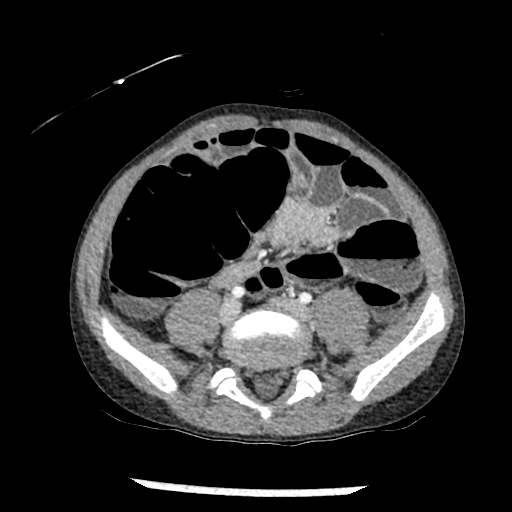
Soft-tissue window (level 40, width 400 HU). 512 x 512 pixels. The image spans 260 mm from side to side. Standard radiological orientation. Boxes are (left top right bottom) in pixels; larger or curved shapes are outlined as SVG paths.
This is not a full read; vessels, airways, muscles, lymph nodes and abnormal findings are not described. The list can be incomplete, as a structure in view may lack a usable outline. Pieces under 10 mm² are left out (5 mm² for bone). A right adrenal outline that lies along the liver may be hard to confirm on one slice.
Axial CT, 8-year-old male, IV contrast given.
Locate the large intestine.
Outline M256 146H269L281 151L289 162L291 175L283 200L254 234L246 251L210 277L189 284L151 321L135 322L125 316L110 296L106 276L112 228L136 180L151 166L180 153H194L209 163H215Z; outline M317 253H330L339 258L343 267V275L337 284L321 289L288 286L259 297L248 295L244 291V281L263 266Z; outline M362 279L384 284L402 293L407 299V304L403 312L391 321L384 322L374 319L358 297L355 290L356 281Z.
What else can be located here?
- Small intestine: outline M250 125L276 126L329 140L378 169L397 193L417 235L422 258L418 286L413 291H403L375 279L355 276L329 245L297 253L265 243L253 257L259 262L254 272L235 285L211 288L210 282L222 270L240 260L258 233L277 216L292 184L290 159L280 148L258 143L213 161L190 150H181L157 160L190 140Z
- Skeleton: outline M103 320H106L131 346L161 365L172 378L175 384L174 389L167 392L159 388L130 361L114 350L107 343L104 337L102 328Z; outline M224 368H229L233 371V376L237 388L249 400L257 406L264 407L269 411V414L266 417L262 415L257 407L241 403L225 394L219 393L216 390L211 384L212 378L218 371Z; outline M262 310L276 312L292 318L297 324L296 329L291 335L284 333L274 334L267 332L254 337L237 338L233 335L232 329L239 319L253 312Z; outline M301 370H308L312 372L317 377L321 385L320 389L312 395L306 396L294 402H290L289 399L296 389L297 375Z; outline M432 294L438 298L443 309L444 324L442 328L406 354L362 399L354 397L352 391L361 371L381 359L404 339L418 321Z
- Outer skin contour: outline M232 103L301 108L337 118L400 167L436 213L449 242L461 284L464 327L459 353L449 376L431 400L412 415L377 429L325 441H220L183 433L127 411L97 385L86 369L72 331L69 289L74 251L92 206L109 181L127 163L170 129L202 110Z